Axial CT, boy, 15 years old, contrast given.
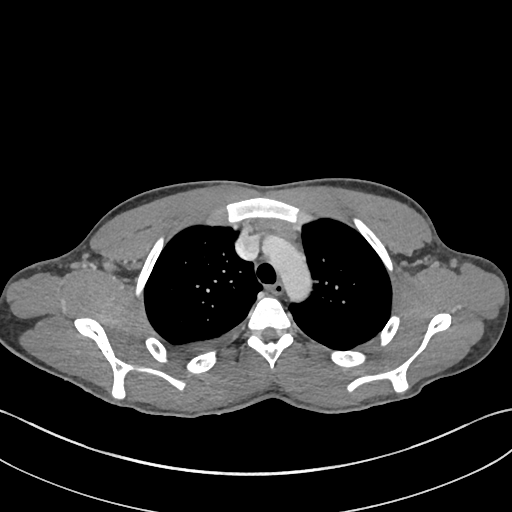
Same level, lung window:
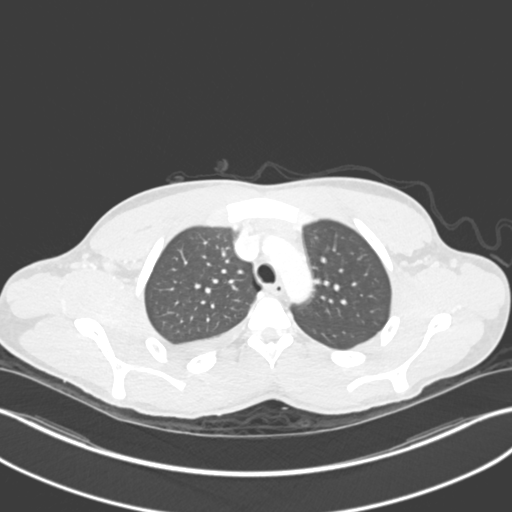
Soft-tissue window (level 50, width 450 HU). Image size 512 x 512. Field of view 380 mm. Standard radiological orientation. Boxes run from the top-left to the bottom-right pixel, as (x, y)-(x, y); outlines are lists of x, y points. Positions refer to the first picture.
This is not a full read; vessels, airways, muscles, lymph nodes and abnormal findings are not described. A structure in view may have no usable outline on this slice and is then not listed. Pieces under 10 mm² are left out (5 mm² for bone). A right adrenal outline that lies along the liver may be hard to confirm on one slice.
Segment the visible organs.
Right lung: outline (192, 226) (219, 226) (235, 232) (233, 250) (239, 258) (251, 263) (253, 281) (259, 290) (247, 314) (230, 329) (206, 339) (171, 343) (150, 322) (144, 303) (144, 289) (166, 245) (179, 232)
Thymus: outline (257, 218) (271, 218) (288, 222) (294, 226) (296, 231) (296, 237) (291, 239) (274, 231) (258, 229) (254, 226) (254, 220)
Vertebral canal: (262, 327)-(276, 340)
Esophagus: (267, 281)-(284, 295)
Left lung: outline (323, 218) (340, 222) (358, 233) (379, 257) (391, 286) (391, 305) (385, 324) (372, 337) (349, 349) (334, 349) (313, 339) (298, 326) (290, 310) (292, 304) (306, 300) (319, 282) (313, 278) (308, 265) (302, 229) (304, 225)
Bone: outline (80, 318) (90, 318) (95, 320) (102, 327) (114, 356) (120, 361) (129, 365) (136, 364) (142, 368) (150, 368) (160, 371) (182, 382) (184, 384) (183, 388) (179, 389) (165, 378) (157, 374) (130, 369) (123, 377) (125, 395) (122, 398) (114, 397) (112, 395) (114, 380) (112, 367) (96, 342) (92, 338) (85, 336) (78, 331) (74, 322); outline (161, 238) (163, 241) (162, 247) (143, 287) (137, 294) (136, 286) (139, 275) (149, 253) (156, 242); outline (151, 337) (155, 338) (164, 347) (166, 360) (165, 361) (158, 361) (147, 348) (146, 340); outline (208, 352) (214, 352) (215, 357) (215, 361) (209, 369) (203, 372) (194, 373) (187, 368) (187, 365) (192, 359); outline (252, 198) (267, 198) (293, 206) (298, 209) (296, 220) (292, 222) (276, 217) (256, 216) (247, 217) (238, 221) (231, 222) (228, 219) (228, 210) (226, 207) (229, 204); outline (263, 298) (273, 298) (278, 301) (289, 320) (289, 326) (283, 327) (279, 330) (269, 325) (260, 330) (252, 329) (249, 327) (248, 324) (250, 321) (251, 314) (259, 301); outline (285, 333) (288, 333) (292, 337) (292, 341) (281, 351) (273, 363) (273, 367) (270, 367) (269, 362) (258, 351) (248, 344) (249, 338) (253, 335) (257, 336) (264, 344) (275, 344); outline (338, 351) (359, 352) (364, 356) (364, 360) (361, 363) (354, 366) (346, 367) (339, 365) (332, 359) (332, 354); outline (439, 313) (449, 314) (451, 317) (450, 324) (444, 330) (434, 333) (428, 340) (426, 346) (410, 362) (405, 374) (408, 385) (406, 389) (403, 391) (396, 391) (391, 380) (388, 378) (373, 379) (361, 383) (351, 391) (347, 388) (354, 380) (358, 378) (385, 373) (403, 364) (417, 351) (423, 341) (429, 323) (433, 317); outline (355, 219) (363, 223) (380, 241) (391, 261) (391, 269) (388, 268) (379, 254) (358, 229) (354, 221); outline (393, 316) (399, 319) (398, 327) (392, 338) (385, 345) (382, 345) (381, 333) (388, 321)
Body surface (skin): outline (322, 178) (366, 180) (401, 192) (422, 208) (447, 246) (483, 258) (499, 269) (510, 287) (510, 312) (497, 342) (480, 361) (459, 373) (433, 381) (412, 397) (356, 411) (324, 413) (279, 399) (264, 399) (224, 413) (180, 417) (145, 413) (105, 401) (36, 367) (1, 345) (1, 289) (24, 268) (74, 248) (122, 202) (155, 188) (187, 182) (225, 180) (272, 186)